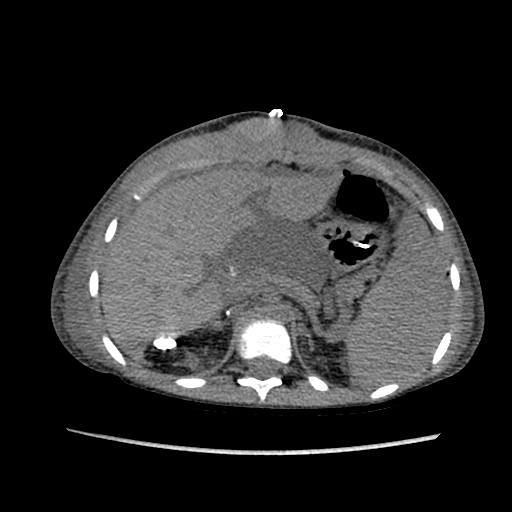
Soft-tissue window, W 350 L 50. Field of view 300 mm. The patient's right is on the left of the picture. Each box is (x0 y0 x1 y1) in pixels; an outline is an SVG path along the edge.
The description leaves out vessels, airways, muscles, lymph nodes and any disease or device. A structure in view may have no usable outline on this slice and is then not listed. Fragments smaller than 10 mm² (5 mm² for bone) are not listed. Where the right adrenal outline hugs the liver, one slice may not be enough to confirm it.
Axial CT image, female, 8 years old.
Outlined structures:
- Liver: outline M220 167H241L279 175L327 171L341 174L328 198L307 217H288L270 209L266 205L270 195L268 187L248 197L242 203L254 210L256 216L236 231L216 255L199 259L200 273L221 294L219 309L185 333L152 339L132 355L123 352L106 325L101 305L104 269L122 228L161 187L183 176Z
- Duodenum: (209 316 222 329)
- Spinal canal: (247 356 278 379)
- Pancreas: outline M268 273L286 275L306 285L319 300L321 304V309L319 311H315L294 291L284 285L267 279L266 274Z
- Left adrenal gland: (297 321 316 354)
- Stomach: outline M336 219L380 227L387 236V243L383 253L374 260L355 269L349 271L340 269L329 258L326 253V245L317 232L319 224Z
- Large intestine: (335 168 389 223)
- Spleen: outline M407 209L421 216L443 252L451 296L449 323L421 370L373 389L356 387L348 368L346 333L358 313L362 297L379 280L392 254L396 227Z
- Bones: (89 272 97 295); (103 337 124 363); (105 220 116 241); (177 378 204 387); outline M250 377L261 381L275 377L278 378L281 381V383L272 386L266 392L265 396L262 399L253 387L242 385L238 382V380L240 379Z; (242 322 289 362); (309 376 327 390); (372 384 397 398); (427 208 442 229); (433 333 450 363); (450 265 459 289)
- Skin surface: outline M250 110H261L277 118L294 114L378 140L408 158L441 193L461 229L475 265L485 312L481 338L471 358L458 373L402 397L367 407L317 411L240 409L181 401L137 389L87 367L63 345L50 313L52 285L72 239L96 203L143 152L161 140L201 122Z